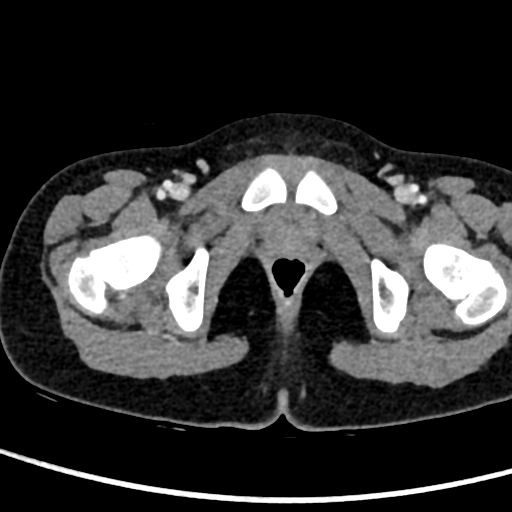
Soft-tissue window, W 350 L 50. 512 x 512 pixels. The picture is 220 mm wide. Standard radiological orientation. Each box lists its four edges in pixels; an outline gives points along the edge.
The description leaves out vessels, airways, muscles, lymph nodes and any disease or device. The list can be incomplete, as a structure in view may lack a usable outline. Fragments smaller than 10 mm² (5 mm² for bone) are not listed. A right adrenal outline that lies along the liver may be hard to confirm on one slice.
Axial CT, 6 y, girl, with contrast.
On this slice:
[{"structure": "bladder", "location": ["outline (286, 204) (305, 208) (316, 218) (319, 224) (319, 234) (310, 244) (286, 246) (276, 245) (265, 240) (263, 235) (264, 218) (273, 208)"], "area": "area 3.7 cm²"},
{"structure": "rectum", "location": ["outline (281, 255) (299, 256) (307, 264) (305, 278) (293, 301) (289, 305) (284, 305) (280, 301) (269, 274) (270, 262) (276, 256)"], "area": "area 2.6 cm²"},
{"structure": "uterus with cervix", "location": ["left=273, top=247, right=295, bottom=253"]},
{"structure": "upper right femur", "location": ["outline (138, 237) (152, 238) (159, 244) (160, 254) (150, 273) (139, 282) (121, 288) (103, 279) (106, 306) (97, 312) (83, 305) (70, 287) (69, 275) (74, 261) (89, 257) (94, 250)"], "area": "area 7.4 cm²"},
{"structure": "upper left femur", "location": ["outline (436, 245) (461, 250) (490, 264) (505, 289) (503, 302) (496, 312) (476, 323) (468, 323) (461, 318) (456, 307) (467, 296) (449, 297) (426, 275) (425, 255) (430, 247)"], "area": "area 7.4 cm²"},
{"structure": "remaining bones", "location": ["outline (201, 248) (208, 254) (202, 319) (197, 328) (192, 331) (187, 331) (179, 325) (172, 313) (166, 286) (176, 274) (188, 266) (196, 251)", "outline (267, 169) (274, 170) (282, 179) (286, 190) (285, 200) (283, 202) (270, 203) (258, 210) (250, 211) (244, 209) (242, 206) (242, 201) (247, 190) (253, 181)", "outline (310, 171) (318, 176) (331, 192) (336, 203) (336, 209) (333, 213) (325, 214) (307, 203) (299, 203) (296, 201) (297, 188) (300, 182)", "outline (375, 259) (389, 270) (399, 274) (408, 288) (404, 316) (400, 320) (397, 328) (392, 332) (382, 331) (378, 328) (373, 317) (371, 263)", "left=455, top=314, right=461, bottom=321"]},
{"structure": "body surface (skin)", "location": ["outline (276, 112) (328, 116) (400, 148) (466, 156) (510, 168) (510, 402) (438, 419) (356, 432) (305, 431) (282, 424) (256, 430) (171, 428) (40, 391) (1, 354) (1, 249) (29, 200) (51, 176) (78, 160) (96, 154) (179, 144) (236, 120)"]}]